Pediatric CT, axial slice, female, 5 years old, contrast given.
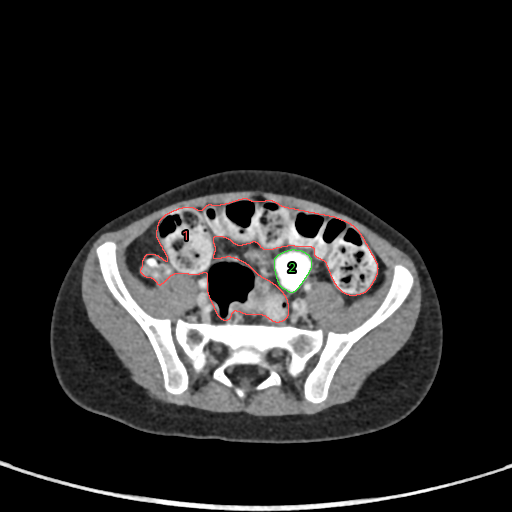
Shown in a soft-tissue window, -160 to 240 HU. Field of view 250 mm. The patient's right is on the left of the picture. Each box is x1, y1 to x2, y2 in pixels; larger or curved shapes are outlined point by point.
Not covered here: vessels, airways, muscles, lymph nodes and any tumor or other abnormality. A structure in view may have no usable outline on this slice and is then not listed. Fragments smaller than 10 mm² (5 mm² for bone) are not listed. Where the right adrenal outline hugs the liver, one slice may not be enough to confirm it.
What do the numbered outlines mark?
1: large intestine
2: small intestine
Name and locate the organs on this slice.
Small intestine: x1=274 y1=249 x2=311 y2=292; about 3.0 cm² on this slice
Large intestine: outline [242, 198, 272, 200, 285, 207, 334, 216, 353, 225, 377, 263, 377, 274, 370, 287, 356, 295, 342, 292, 334, 283, 326, 263, 314, 255, 310, 246, 263, 249, 254, 241, 237, 245, 225, 237, 215, 236, 214, 258, 230, 256, 245, 262, 275, 284, 288, 303, 288, 315, 279, 322, 261, 314, 235, 310, 229, 319, 223, 320, 209, 298, 205, 272, 175, 273, 160, 285, 140, 272, 146, 254, 167, 260, 156, 237, 158, 222, 165, 214, 182, 207, 201, 210, 208, 204, 219, 205]; about 37.0 cm² on this slice
Skeleton: outline [107, 242, 111, 242, 115, 246, 117, 269, 131, 298, 149, 316, 169, 322, 175, 351, 187, 376, 187, 385, 180, 393, 168, 393, 166, 391, 164, 373, 150, 339, 134, 317, 114, 296, 104, 279, 97, 251, 100, 246]; outline [180, 321, 213, 326, 292, 327, 311, 332, 319, 331, 322, 345, 296, 373, 290, 368, 292, 351, 280, 346, 269, 347, 264, 356, 267, 363, 265, 366, 253, 362, 235, 362, 226, 366, 223, 369, 229, 382, 226, 384, 214, 374, 235, 351, 222, 341, 209, 339, 202, 348, 203, 363, 197, 368, 175, 336]; x1=260 y1=373 x2=279 y2=387; outline [398, 266, 406, 269, 411, 275, 412, 283, 406, 296, 385, 319, 352, 344, 337, 366, 324, 399, 318, 402, 309, 400, 305, 394, 306, 381, 320, 359, 328, 335, 331, 333, 349, 333, 366, 322, 379, 309, 386, 298, 392, 285, 394, 270]
Outer skin contour: outline [242, 169, 290, 172, 325, 184, 393, 227, 419, 253, 439, 302, 443, 333, 441, 357, 426, 395, 411, 413, 397, 423, 366, 435, 306, 444, 183, 439, 145, 433, 94, 414, 73, 402, 62, 389, 50, 354, 52, 311, 62, 280, 87, 240, 109, 221, 172, 188, 209, 174]